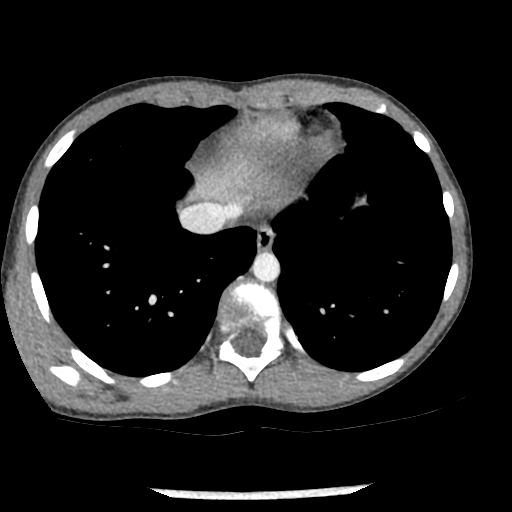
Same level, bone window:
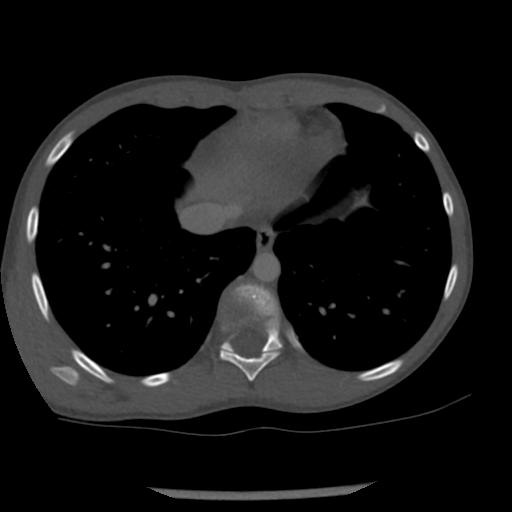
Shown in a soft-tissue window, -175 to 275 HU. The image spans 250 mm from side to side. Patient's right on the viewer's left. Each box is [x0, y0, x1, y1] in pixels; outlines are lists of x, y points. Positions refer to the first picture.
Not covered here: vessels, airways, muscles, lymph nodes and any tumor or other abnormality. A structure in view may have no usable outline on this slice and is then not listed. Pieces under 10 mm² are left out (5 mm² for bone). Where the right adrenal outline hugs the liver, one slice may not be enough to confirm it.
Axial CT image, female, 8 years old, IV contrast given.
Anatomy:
Vertebral canal: outline 247,329 256,330 265,338 265,343 260,349 261,353 257,356 248,357 242,355 238,353 232,346 231,343 238,334
Right lung: outline 135,104 150,104 158,108 189,106 200,110 226,106 233,110 226,121 195,144 181,165 190,179 173,201 173,209 179,226 192,234 209,236 242,227 255,233 255,254 249,266 219,294 215,316 199,348 178,367 148,375 113,371 89,357 75,343 52,312 36,262 40,199 50,171 81,134 111,114 with a hole 151,293 158,296 154,306 147,304
Left lung: outline 334,102 385,116 409,135 433,167 451,239 451,263 439,306 429,326 400,355 359,371 325,365 304,348 280,304 278,279 282,266 273,249 278,235 273,227 276,220 308,202 316,190 321,171 346,152 348,142 342,122 327,107 with a hole 362,188 370,192 370,208 359,208 343,221 327,218 319,224 306,223 337,205 354,189
Heart: outline 273,109 286,109 297,118 299,132 293,140 273,145 237,147 221,147 219,145 220,136 228,126 252,114
Esophagus: [258, 226, 272, 251]
Liver: outline 322,132 334,138 336,149 311,174 303,190 273,213 248,216 241,203 221,203 215,199 184,202 197,186 190,166 209,159 216,152 282,146
Bone: [25, 206, 37, 243]; outline 34,272 39,277 47,300 49,318 48,321 42,315 32,291 31,275; outline 71,131 73,131 71,143 56,161 51,165 47,166 45,164 45,161 52,148 64,135; [50, 366, 79, 385]; outline 72,349 78,350 98,365 113,380 113,382 108,383 97,378 80,367 72,357; [140, 373, 170, 387]; outline 247,283 262,285 273,295 279,313 278,337 282,344 279,354 266,364 251,381 235,364 223,360 219,356 220,346 225,341 229,341 237,354 247,358 259,357 267,341 264,324 253,318 233,294 233,291 239,285; [286, 329, 301, 349]; outline 399,359 403,360 403,362 399,368 392,374 376,380 369,381 363,381 358,379 357,377 361,373; [414, 131, 430, 151]; [443, 192, 454, 216]; [444, 264, 458, 299]
Body surface (skin): outline 282,74 325,74 374,86 405,107 429,133 461,192 469,221 470,280 453,322 427,356 403,378 371,397 336,409 294,412 243,406 183,419 118,421 85,421 59,413 46,401 32,379 1,301 1,244 20,184 38,149 51,132 81,105 128,82 160,76 240,81